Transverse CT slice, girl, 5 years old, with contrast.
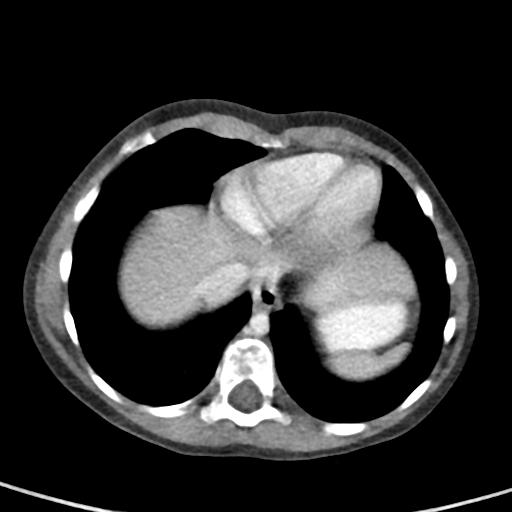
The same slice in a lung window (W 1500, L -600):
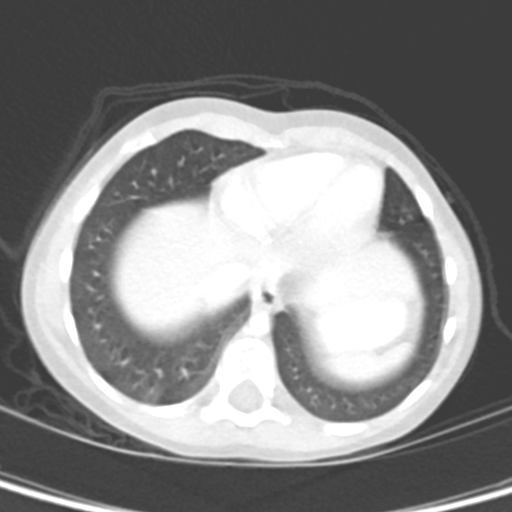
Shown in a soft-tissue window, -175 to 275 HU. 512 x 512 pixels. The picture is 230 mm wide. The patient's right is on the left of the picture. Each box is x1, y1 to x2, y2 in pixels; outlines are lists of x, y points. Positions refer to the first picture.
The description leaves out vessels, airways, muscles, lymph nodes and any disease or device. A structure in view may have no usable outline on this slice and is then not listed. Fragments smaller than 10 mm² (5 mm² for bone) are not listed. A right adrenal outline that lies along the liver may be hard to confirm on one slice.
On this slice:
| Label | Position |
|---|---|
| Right lung | outline [185, 129, 200, 130, 228, 140, 241, 140, 263, 149, 264, 153, 217, 177, 203, 201, 176, 202, 147, 209, 127, 231, 119, 246, 113, 273, 115, 295, 136, 326, 158, 335, 176, 333, 202, 317, 215, 314, 245, 294, 249, 297, 250, 308, 246, 321, 224, 344, 212, 375, 199, 391, 178, 403, 152, 405, 136, 401, 113, 387, 86, 358, 70, 306, 70, 274, 80, 226, 104, 184, 135, 153] |
| Left lung | outline [386, 167, 392, 168, 412, 192, 421, 212, 433, 227, 441, 249, 448, 294, 441, 344, 437, 358, 424, 379, 392, 409, 362, 421, 329, 421, 306, 410, 284, 386, 276, 366, 270, 334, 272, 317, 288, 306, 294, 309, 315, 365, 325, 376, 346, 385, 362, 387, 379, 382, 399, 370, 412, 355, 420, 332, 424, 302, 409, 260, 376, 230] |
| Heart | outline [311, 152, 355, 155, 378, 168, 381, 177, 379, 196, 371, 228, 359, 246, 326, 256, 293, 254, 260, 241, 211, 207, 215, 185, 229, 172, 274, 154] |
| Esophagus | x1=253 y1=281 x2=281 y2=309 |
| Liver | outline [173, 206, 202, 206, 212, 210, 257, 242, 257, 258, 246, 285, 232, 298, 173, 325, 150, 327, 127, 309, 119, 285, 120, 267, 126, 248, 145, 217, 157, 208]; outline [378, 243, 387, 245, 405, 264, 415, 288, 413, 299, 406, 301, 392, 296, 322, 313, 316, 313, 303, 304, 300, 299, 300, 284, 305, 278, 360, 248] |
| Spleen | outline [403, 342, 409, 344, 409, 349, 405, 356, 385, 372, 369, 379, 351, 380, 341, 377, 333, 372, 326, 364, 327, 357, 336, 351, 367, 350, 381, 356] |
| Stomach | outline [389, 298, 400, 299, 407, 310, 405, 327, 395, 339, 386, 345, 372, 349, 346, 348, 329, 352, 324, 349, 316, 334, 315, 318, 344, 308] |
| Bones | x1=59 y1=250 x2=71 y2=280; x1=64 y1=310 x2=77 y2=343; x1=74 y1=188 x2=97 y2=221; outline [91, 372, 99, 377, 113, 390, 119, 399, 118, 401, 111, 398, 100, 389, 93, 380]; x1=120 y1=133 x2=153 y2=153; x1=146 y1=401 x2=190 y2=417; outline [245, 338, 259, 340, 271, 354, 272, 393, 264, 395, 250, 378, 245, 377, 229, 391, 226, 401, 234, 409, 244, 414, 250, 414, 260, 409, 267, 402, 281, 414, 284, 422, 272, 417, 262, 419, 250, 426, 239, 425, 226, 417, 208, 421, 201, 417, 202, 410, 208, 408, 216, 399, 218, 402, 222, 399, 217, 372, 224, 364, 226, 351, 232, 344]; x1=256 y1=135 x2=282 y2=147; x1=325 y1=424 x2=364 y2=435; outline [426, 381, 429, 381, 429, 385, 424, 392, 408, 406, 401, 408, 401, 406, 412, 392]; x1=417 y1=189 x2=432 y2=216; x1=444 y1=318 x2=455 y2=340; x1=446 y1=258 x2=456 y2=283 |
| Skin surface | outline [192, 99, 224, 100, 269, 112, 325, 111, 359, 118, 402, 144, 432, 181, 471, 251, 479, 286, 479, 317, 473, 344, 456, 379, 434, 408, 408, 430, 356, 451, 309, 460, 187, 455, 144, 441, 113, 425, 72, 394, 43, 360, 28, 329, 23, 306, 24, 273, 38, 233, 73, 180, 122, 129, 156, 108] |